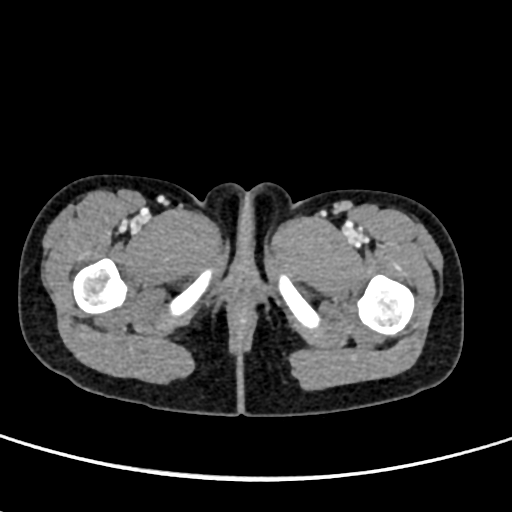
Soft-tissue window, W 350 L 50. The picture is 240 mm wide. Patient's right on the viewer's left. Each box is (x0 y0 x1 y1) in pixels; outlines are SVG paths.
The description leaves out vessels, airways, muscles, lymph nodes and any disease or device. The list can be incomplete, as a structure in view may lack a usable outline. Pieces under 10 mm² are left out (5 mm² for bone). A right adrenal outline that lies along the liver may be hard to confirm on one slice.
Pediatric CT, axial slice, female aged 4, with contrast.
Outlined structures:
Upper right femur at (74 258 125 312). Upper left femur at (358 275 413 334). The remaining bones are at outline M207 270L210 272V276L204 290L186 310L179 314H174L171 309L172 302Z; outline M283 275L290 281L297 292L317 315L318 322L316 326L309 327L304 325L291 310L280 291V278Z. The body surface (skin) is at outline M102 174L156 178L197 193L223 184H272L301 197L333 190L366 189L390 192L418 202L443 225L461 266L464 329L457 362L440 383L401 403L311 419L263 421L183 417L81 389L46 367L27 345L18 317V273L26 237L43 206L66 185Z.